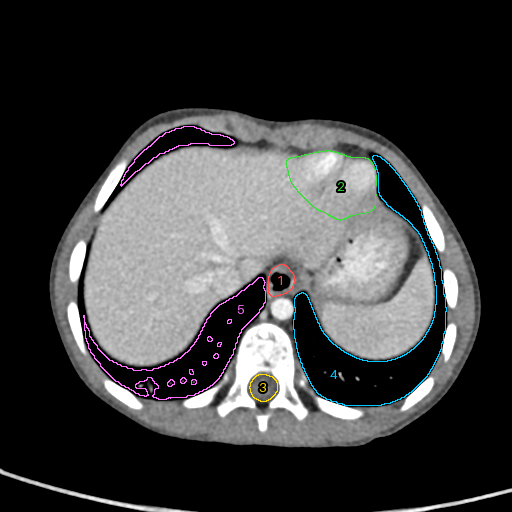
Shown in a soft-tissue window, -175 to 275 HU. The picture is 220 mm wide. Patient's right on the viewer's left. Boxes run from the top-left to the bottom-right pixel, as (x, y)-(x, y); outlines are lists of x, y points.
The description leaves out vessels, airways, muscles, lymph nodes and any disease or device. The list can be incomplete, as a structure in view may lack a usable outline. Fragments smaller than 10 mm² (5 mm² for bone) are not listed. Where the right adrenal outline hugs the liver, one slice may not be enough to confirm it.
Axial CT, boy aged 5, contrast given.
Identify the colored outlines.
1: esophagus
2: heart
3: spinal canal
4: left lung
5: right lung
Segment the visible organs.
The spinal canal is at (249, 374)-(277, 401). The right lung is at outline (258, 277) (265, 282) (263, 306) (241, 330) (233, 354) (219, 378) (194, 395) (166, 399) (153, 397) (158, 386) (150, 377) (135, 385) (145, 388) (148, 394) (139, 395) (115, 381) (88, 348) (83, 315) (89, 335) (110, 360) (134, 370) (163, 366) (190, 348) (206, 319) (219, 304) (235, 296); outline (183, 126) (194, 126) (212, 134) (227, 136) (232, 139) (234, 143) (231, 145) (209, 145) (207, 143) (179, 145) (154, 157) (136, 171) (121, 186) (120, 185) (128, 167) (144, 149) (165, 132). Left lung at outline (373, 155) (389, 163) (421, 210) (441, 268) (446, 307) (445, 331) (432, 368) (411, 392) (381, 405) (344, 405) (318, 394) (302, 367) (293, 329) (295, 296) (301, 292) (307, 295) (321, 329) (334, 344) (368, 361) (394, 359) (412, 349) (428, 330) (436, 303) (434, 273) (428, 252) (412, 225) (379, 195). The heart is at outline (326, 150) (351, 157) (365, 157) (372, 162) (376, 175) (376, 195) (375, 206) (371, 211) (339, 220) (313, 207) (293, 186) (286, 160). Esophagus at (267, 264)-(294, 296). Liver at outline (191, 148) (264, 151) (278, 155) (292, 188) (310, 208) (334, 220) (339, 232) (328, 254) (312, 268) (306, 268) (286, 255) (279, 255) (246, 281) (234, 267) (224, 264) (190, 277) (185, 283) (189, 292) (213, 291) (191, 339) (180, 351) (155, 363) (126, 363) (102, 346) (90, 322) (85, 286) (94, 239) (108, 209) (135, 178) (163, 157). The spleen is at outline (423, 257) (427, 259) (431, 271) (433, 310) (424, 333) (410, 348) (391, 357) (368, 358) (352, 353) (328, 335) (320, 316) (325, 302) (348, 305) (388, 302) (398, 293). The stomach is at outline (365, 214) (391, 218) (401, 223) (405, 230) (408, 253) (394, 287) (385, 298) (375, 302) (320, 297) (314, 283) (314, 272) (334, 249) (346, 222). Bones at (67, 302)-(84, 352); (69, 241)-(85, 281); outline (123, 162) (125, 163) (125, 166) (119, 180) (101, 207) (95, 210) (94, 206) (96, 198) (102, 186) (110, 173) (119, 164); (104, 380)-(141, 409); outline (226, 375) (229, 378) (229, 380) (222, 386) (217, 388) (207, 404) (201, 407) (194, 408) (189, 408) (184, 405) (185, 401) (190, 398) (197, 396) (212, 388) (215, 388); outline (263, 323) (277, 326) (289, 339) (293, 357) (293, 388) (307, 412) (302, 419) (298, 419) (284, 407) (270, 407) (271, 401) (280, 390) (279, 382) (270, 370) (258, 371) (247, 383) (246, 391) (253, 400) (254, 407) (238, 406) (223, 416) (218, 412) (218, 407) (236, 380) (237, 358) (244, 336) (251, 328); (257, 415)-(268, 431); (300, 379)-(304, 385); (317, 398)-(361, 419); (402, 378)-(433, 410); (423, 206)-(444, 251); (443, 324)-(456, 360); (444, 270)-(458, 307). Skin surface: outline (202, 109) (235, 111) (276, 120) (327, 119) (363, 127) (384, 138) (405, 157) (448, 214) (467, 249) (477, 279) (480, 297) (477, 332) (463, 366) (448, 389) (405, 426) (360, 445) (337, 448) (237, 446) (191, 441) (161, 434) (137, 423) (103, 400) (80, 376) (58, 331) (50, 300) (50, 271) (62, 234) (85, 196) (142, 126) (172, 112).